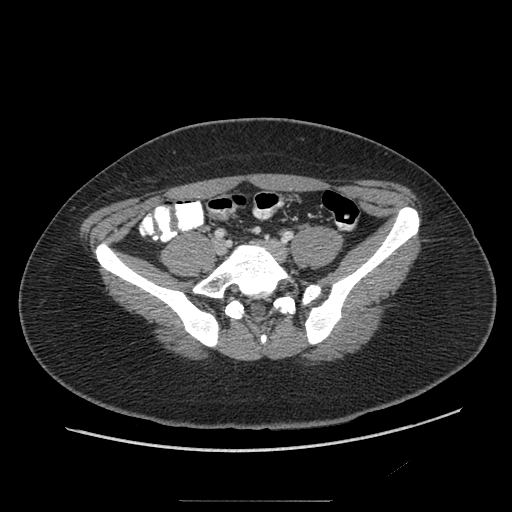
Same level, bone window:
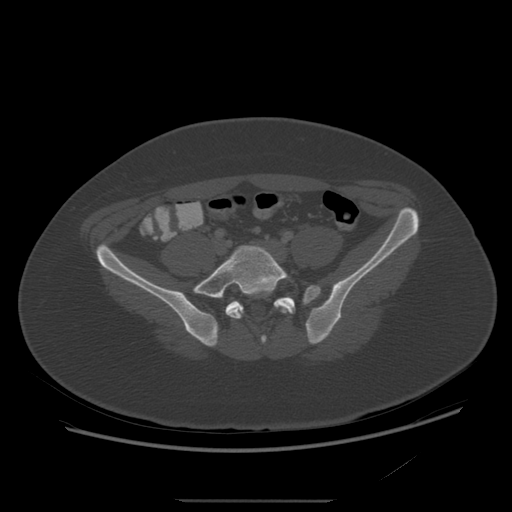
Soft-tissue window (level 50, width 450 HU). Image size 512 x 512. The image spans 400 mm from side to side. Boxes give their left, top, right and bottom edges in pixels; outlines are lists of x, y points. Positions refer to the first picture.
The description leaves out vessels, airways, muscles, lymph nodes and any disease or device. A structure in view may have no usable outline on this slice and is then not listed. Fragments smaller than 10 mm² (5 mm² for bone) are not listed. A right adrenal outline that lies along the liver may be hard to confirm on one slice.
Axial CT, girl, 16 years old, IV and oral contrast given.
Anatomy:
Large intestine: left=138, top=224, right=145, bottom=236; outline (236, 193) (245, 195) (247, 198) (247, 202) (244, 205) (240, 206) (229, 218) (225, 220) (212, 219) (207, 210) (207, 201) (224, 194); outline (262, 190) (278, 192) (286, 196) (292, 197) (293, 200) (290, 200) (281, 206) (269, 219) (261, 220) (252, 214) (252, 207) (254, 195); outline (326, 189) (332, 189) (340, 192) (358, 204) (360, 208) (359, 217) (355, 226) (351, 230) (341, 230) (336, 225) (332, 213) (320, 204) (320, 196)
Small intestine: outline (173, 200) (199, 200) (202, 206) (203, 223) (197, 227) (178, 233) (167, 241) (156, 240) (146, 231) (143, 222) (144, 218) (151, 209)
Bones: outline (102, 244) (105, 244) (126, 266) (138, 275) (160, 287) (182, 292) (199, 310) (210, 314) (217, 323) (217, 342) (212, 346) (202, 343) (185, 329) (181, 318) (165, 302) (103, 267) (96, 255) (98, 246); outline (243, 245) (264, 248) (286, 273) (287, 277) (280, 279) (272, 291) (267, 294) (263, 291) (257, 294) (245, 294) (236, 283) (230, 283) (224, 289) (220, 298) (194, 292) (193, 289) (197, 284) (208, 277) (239, 246); outline (234, 300) (239, 302) (243, 307) (241, 317) (239, 318) (232, 318) (225, 312) (226, 306); left=261, top=335, right=266, bottom=342; outline (286, 296) (289, 296) (294, 301) (294, 311) (292, 313) (288, 311) (283, 313) (281, 311) (282, 308) (280, 306) (274, 306) (273, 303) (278, 298); outline (311, 285) (318, 286) (319, 293) (316, 297) (307, 303) (304, 303) (304, 294) (306, 289); outline (406, 207) (417, 213) (417, 231) (353, 285) (341, 307) (341, 317) (334, 324) (331, 331) (321, 341) (309, 342) (305, 324) (312, 309) (320, 306) (329, 297) (332, 286) (336, 282) (361, 267) (377, 251) (391, 231) (399, 211)
Skin surface: outline (233, 118) (289, 118) (346, 130) (401, 154) (444, 188) (471, 226) (495, 283) (495, 315) (491, 330) (480, 351) (466, 367) (413, 399) (346, 423) (305, 429) (196, 429) (162, 425) (100, 407) (63, 386) (42, 367) (26, 342) (18, 297) (28, 259) (58, 211) (94, 176) (149, 140) (183, 126)